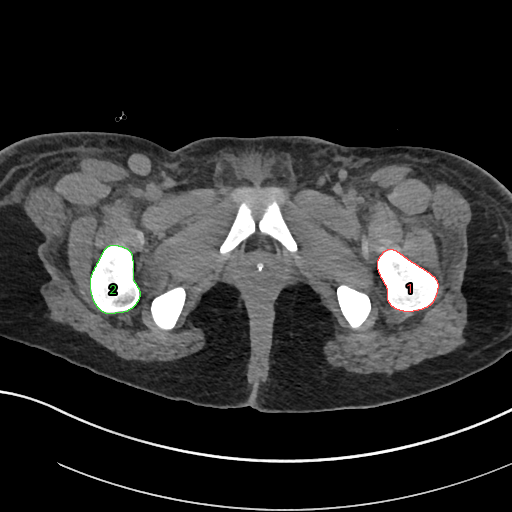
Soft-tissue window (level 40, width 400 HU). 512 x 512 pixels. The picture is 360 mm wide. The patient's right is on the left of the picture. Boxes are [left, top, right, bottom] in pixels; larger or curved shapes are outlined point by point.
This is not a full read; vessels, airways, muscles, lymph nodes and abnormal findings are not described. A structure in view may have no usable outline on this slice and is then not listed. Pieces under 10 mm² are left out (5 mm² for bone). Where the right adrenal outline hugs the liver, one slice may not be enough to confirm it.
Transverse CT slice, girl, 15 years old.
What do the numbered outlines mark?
1: left proximal femur
2: right proximal femur
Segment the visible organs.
Right proximal femur at outline 109,245 122,246 131,252 133,279 140,291 136,304 123,312 105,313 101,311 94,303 90,292 92,271 103,250. Left proximal femur: outline 387,249 396,250 435,277 438,288 436,296 430,305 413,311 399,310 390,305 387,300 386,286 377,269 377,260 382,252. Other bones at [151, 287, 185, 328]; outline 242,204 245,204 250,211 250,216 253,221 254,230 232,249 222,253 220,251 220,248 227,238; outline 274,202 277,205 281,217 296,244 296,249 294,251 289,250 278,239 269,233 263,232 260,229 260,221 263,218 268,207; [337, 285, 370, 327]. Skin surface: outline 52,132 117,132 170,149 217,136 309,136 346,147 417,146 460,156 488,172 511,191 511,352 454,383 388,405 309,413 269,413 242,406 206,407 168,399 109,379 37,347 1,337 0,150 19,140.